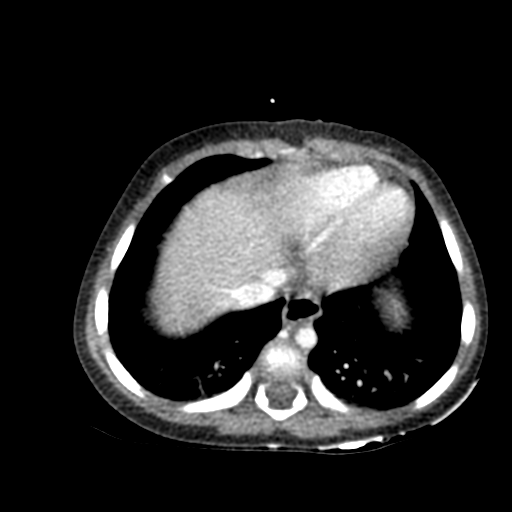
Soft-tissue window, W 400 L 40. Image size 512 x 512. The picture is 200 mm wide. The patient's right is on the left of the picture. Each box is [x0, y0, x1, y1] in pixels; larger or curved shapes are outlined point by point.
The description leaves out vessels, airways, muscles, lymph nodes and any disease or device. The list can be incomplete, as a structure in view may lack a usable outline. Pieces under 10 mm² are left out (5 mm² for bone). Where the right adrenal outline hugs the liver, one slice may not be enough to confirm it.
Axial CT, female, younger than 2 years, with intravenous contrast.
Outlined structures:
Right lung: outline 218,154 232,154 265,163 206,187 182,207 159,246 147,294 148,318 161,333 183,337 228,312 281,299 281,327 231,387 210,396 173,400 141,385 117,357 108,327 109,295 116,270 153,199 190,164; 26.3 cm²
Liver: outline 210,186 264,194 293,260 285,267 263,271 240,283 234,290 231,305 201,325 180,333 169,332 161,326 154,308 162,250 180,214 202,190; 19.8 cm²
Spinal canal: [268, 382, 294, 403]
Heart: outline 352,162 374,163 397,173 411,190 413,213 401,247 380,270 351,283 330,286 316,281 303,267 282,226 276,202 287,187 314,170; 19.7 cm²
Esophagus: outline 294,292 305,293 319,299 321,304 319,314 310,323 294,326 286,325 283,323 282,311 284,304 287,297; 1.7 cm²
Left lung: outline 417,189 431,209 457,280 461,316 459,340 453,358 441,375 414,397 399,397 394,389 383,399 363,396 357,391 347,394 335,391 308,362 320,338 315,323 324,314 328,302 340,301 358,315 370,315 381,332 392,339 402,338 420,323 422,309 419,296 402,269 416,218; 21.4 cm²
Spleen: outline 385,288 394,290 403,302 406,312 406,322 405,325 399,329 391,329 389,327 378,306 376,299 377,292 378,290; 1.4 cm²
Bones: [95, 289, 107, 334]; outline 106,351 109,351 115,357 136,382 139,386 139,390 143,395 142,396 128,389 117,378 108,363; [111, 225, 133, 269]; outline 246,373 249,373 250,375 249,387 244,396 234,405 211,411 188,412 183,409 185,406 189,404 213,398 228,391 235,386; outline 261,385 264,387 264,394 268,401 267,406 270,409 288,410 292,408 293,401 299,391 298,388 301,389 305,397 306,403 302,408 284,419 275,419 263,410 255,400 258,389; [312, 376, 347, 411]; outline 453,366 456,367 456,372 448,386 429,403 417,407 417,400; [441, 220, 462, 270]; [461, 303, 475, 343]
Skin surface: outline 290,118 334,121 388,134 410,146 437,172 473,242 485,282 489,326 479,373 470,390 441,419 386,447 377,447 362,440 344,442 332,454 238,452 186,447 122,416 100,396 87,378 72,340 72,319 80,281 94,244 116,202 138,167 157,147 184,132 213,123